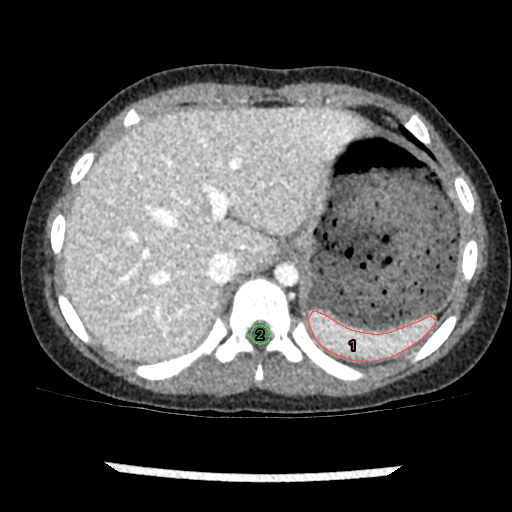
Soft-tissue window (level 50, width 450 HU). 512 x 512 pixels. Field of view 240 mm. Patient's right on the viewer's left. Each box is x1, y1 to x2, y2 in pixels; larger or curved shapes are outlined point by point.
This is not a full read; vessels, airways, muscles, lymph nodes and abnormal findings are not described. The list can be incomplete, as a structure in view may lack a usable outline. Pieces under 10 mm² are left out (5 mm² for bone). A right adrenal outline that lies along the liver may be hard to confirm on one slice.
Transverse CT slice, 7-year-old female, with intravenous contrast.
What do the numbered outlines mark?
1: spleen
2: vertebral canal
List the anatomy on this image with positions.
Vertebral canal: x1=250 y1=325 x2=270 y2=344
Esophagus: x1=289 y1=236 x2=301 y2=256
Liver: outline [192, 107, 339, 107, 368, 118, 376, 126, 343, 135, 330, 146, 305, 222, 297, 231, 277, 242, 274, 252, 262, 266, 249, 269, 219, 287, 211, 322, 197, 342, 167, 357, 127, 357, 102, 344, 81, 319, 72, 302, 65, 274, 65, 245, 70, 217, 88, 173, 117, 140, 158, 114]
Spleen: outline [312, 311, 325, 314, 352, 330, 373, 334, 390, 332, 427, 316, 433, 317, 435, 323, 421, 339, 396, 355, 373, 361, 356, 361, 328, 351, 315, 340, 308, 324, 308, 317]
Stomach: outline [366, 129, 377, 130, 393, 138, 437, 167, 453, 190, 463, 225, 457, 284, 447, 305, 440, 311, 382, 332, 356, 329, 318, 309, 306, 311, 303, 306, 306, 277, 300, 231, 312, 213, 331, 148, 344, 136]
Bone: x1=50 y1=216 x2=65 y2=251; outline [61, 297, 67, 299, 74, 309, 88, 336, 87, 340, 81, 339, 73, 331, 66, 321, 59, 304, 59, 299]; x1=71 y1=154 x2=93 y2=182; x1=124 y1=111 x2=139 y2=125; outline [250, 282, 267, 282, 282, 291, 287, 303, 290, 338, 292, 331, 302, 324, 320, 350, 358, 372, 359, 377, 341, 379, 324, 370, 304, 353, 299, 360, 292, 361, 280, 351, 268, 349, 274, 335, 269, 324, 262, 319, 253, 322, 245, 333, 251, 349, 238, 352, 228, 361, 221, 361, 211, 351, 163, 379, 149, 379, 137, 372, 141, 366, 193, 351, 206, 339, 217, 320, 226, 329, 220, 341, 222, 344, 232, 332, 230, 317, 236, 294]; x1=256 y1=368 x2=262 y2=379; x1=407 y1=116 x2=429 y2=142; outline [450, 317, 453, 317, 455, 319, 455, 322, 453, 328, 445, 340, 431, 353, 425, 357, 418, 359, 416, 355, 420, 349, 434, 332]; x1=455 y1=178 x2=473 y2=211; x1=462 y1=241 x2=477 y2=278
Body surface (skin): outline [197, 64, 239, 64, 264, 68, 342, 66, 367, 70, 401, 82, 421, 94, 458, 132, 481, 162, 495, 189, 510, 228, 511, 253, 510, 301, 488, 347, 467, 372, 437, 391, 366, 409, 333, 414, 226, 413, 165, 409, 114, 399, 79, 383, 49, 357, 30, 323, 20, 275, 24, 227, 44, 174, 74, 133, 121, 90, 157, 72]